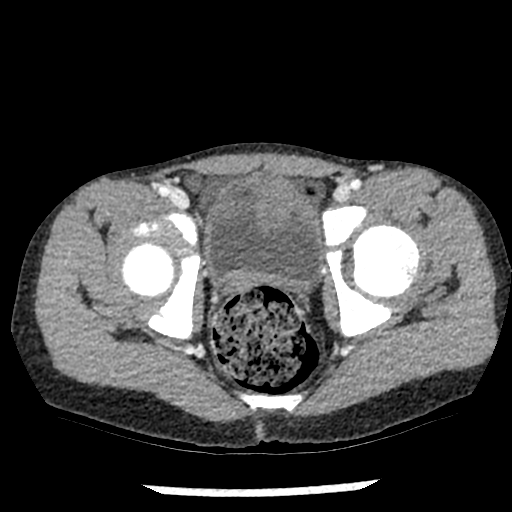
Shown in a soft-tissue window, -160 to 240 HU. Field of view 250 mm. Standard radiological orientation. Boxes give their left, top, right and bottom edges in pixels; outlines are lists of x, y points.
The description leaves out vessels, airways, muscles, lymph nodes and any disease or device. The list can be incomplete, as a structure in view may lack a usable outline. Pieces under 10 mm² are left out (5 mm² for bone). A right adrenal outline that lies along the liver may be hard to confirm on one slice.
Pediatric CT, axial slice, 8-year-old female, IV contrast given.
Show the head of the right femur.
At left=122, top=243, right=175, bottom=297.
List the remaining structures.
- Small bowel: outline (255, 170) (285, 178) (316, 178) (321, 181) (325, 191) (319, 202) (318, 220) (314, 221) (304, 215) (295, 214) (273, 229) (262, 229) (257, 225) (253, 214) (254, 202) (260, 189) (256, 184) (226, 185) (213, 198) (206, 212) (200, 208) (200, 202) (186, 189) (182, 180) (183, 174) (235, 177) (244, 176); left=282, top=280, right=313, bottom=293
- Bladder: outline (235, 184) (257, 187) (251, 211) (258, 229) (265, 232) (276, 230) (294, 216) (306, 218) (318, 227) (321, 271) (317, 280) (300, 282) (256, 269) (233, 269) (222, 282) (212, 282) (204, 251) (207, 221) (216, 197)
- Rectum: outline (262, 284) (276, 286) (289, 293) (320, 350) (320, 362) (314, 373) (298, 388) (282, 395) (260, 394) (234, 383) (218, 363) (210, 339) (210, 324) (221, 304) (245, 288)
- Uterus with cervix: outline (233, 271) (263, 272) (273, 276) (277, 276) (281, 279) (281, 281) (279, 283) (255, 282) (229, 291) (224, 286) (224, 282) (230, 273)
- Head of the left femur: outline (378, 225) (393, 226) (405, 232) (415, 241) (419, 251) (419, 262) (413, 283) (406, 291) (394, 297) (371, 295) (360, 288) (353, 279) (354, 242) (364, 230)
- Remaining bones: left=136, top=224, right=149, bottom=234; outline (190, 256) (197, 256) (199, 258) (199, 267) (191, 307) (191, 331) (186, 337) (173, 337) (157, 331) (150, 326) (149, 321) (170, 297) (182, 272) (182, 261); outline (172, 214) (183, 214) (191, 220) (195, 227) (196, 235) (196, 239) (193, 243) (185, 239) (182, 233) (169, 218); left=244, top=396, right=299, bottom=409; left=323, top=206, right=365, bottom=245; outline (337, 250) (341, 253) (340, 273) (346, 285) (368, 300) (380, 304) (389, 310) (389, 316) (386, 320) (355, 335) (347, 335) (340, 326) (338, 297) (327, 260) (328, 253)
- Body surface (skin): outline (251, 142) (290, 144) (350, 158) (418, 164) (454, 178) (483, 201) (510, 252) (510, 300) (485, 367) (465, 395) (420, 418) (360, 439) (317, 445) (266, 444) (241, 448) (202, 447) (140, 435) (68, 413) (44, 397) (16, 343) (12, 315) (26, 250) (46, 216) (70, 193) (98, 176) (216, 146)